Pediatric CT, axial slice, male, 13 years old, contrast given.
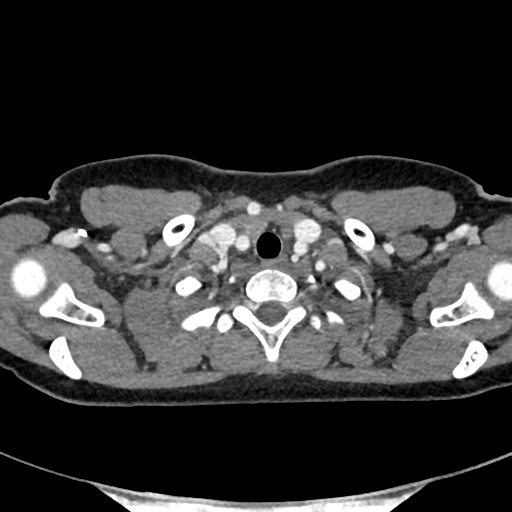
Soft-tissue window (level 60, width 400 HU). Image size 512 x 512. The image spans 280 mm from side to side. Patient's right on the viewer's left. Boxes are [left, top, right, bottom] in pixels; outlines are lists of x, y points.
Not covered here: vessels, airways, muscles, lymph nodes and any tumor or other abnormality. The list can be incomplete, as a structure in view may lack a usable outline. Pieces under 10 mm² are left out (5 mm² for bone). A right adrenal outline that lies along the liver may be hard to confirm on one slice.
Anatomy:
- Spinal canal: outline 266,300 277,301 282,304 284,308 283,318 274,325 266,325 262,323 256,315 257,308 262,302
- Esophagus: [259, 251, 288, 268]
- Skeleton: outline 26,260 34,261 40,265 45,276 43,286 35,294 29,296 22,295 17,291 12,279 14,269 22,261; outline 63,283 67,284 71,288 77,300 101,311 104,320 100,326 74,323 59,317 45,316 40,313 39,310 41,306 56,292; outline 62,336 65,339 73,362 81,372 81,375 78,378 73,378 66,374 55,364 49,355 50,346 53,341 56,338; outline 183,214 189,214 193,217 194,221 192,228 189,233 178,244 170,246 164,240 163,229 170,220; [176, 276, 200, 295]; outline 213,307 217,307 219,309 215,314 210,325 201,325 192,330 183,327 182,324 188,317 202,310; [217, 314, 232, 331]; outline 237,306 246,307 260,322 269,327 277,325 284,319 288,312 294,308 301,307 305,311 305,314 292,326 282,340 278,349 277,358 274,361 270,361 267,358 264,346 257,336 233,315 234,309; outline 264,270 276,270 289,276 295,283 295,295 287,302 283,302 278,299 267,299 256,302 250,298 246,292 246,286 253,276; [312, 317, 320, 328]; [327, 312, 341, 322]; [335, 279, 360, 299]; outline 349,218 356,219 369,228 373,235 373,246 371,249 362,251 346,233 344,226 345,221; outline 468,283 472,284 477,294 492,309 493,315 490,318 475,317 451,326 434,326 430,321 432,311 435,308 442,308 456,302 461,297 464,288; outline 473,340 478,341 483,345 487,353 487,357 485,361 472,373 463,377 456,377 453,374 453,371 462,359 470,342; outline 501,263 510,264 511,269 511,293 510,298 508,299 505,299 496,294 488,283 488,279 492,269 497,264
- Outer skin contour: outline 136,154 173,154 223,168 263,172 298,170 364,154 401,156 445,166 468,176 491,192 509,196 510,386 445,401 339,400 329,403 243,402 191,407 94,407 47,395 1,369 1,202 42,194 59,176 77,166